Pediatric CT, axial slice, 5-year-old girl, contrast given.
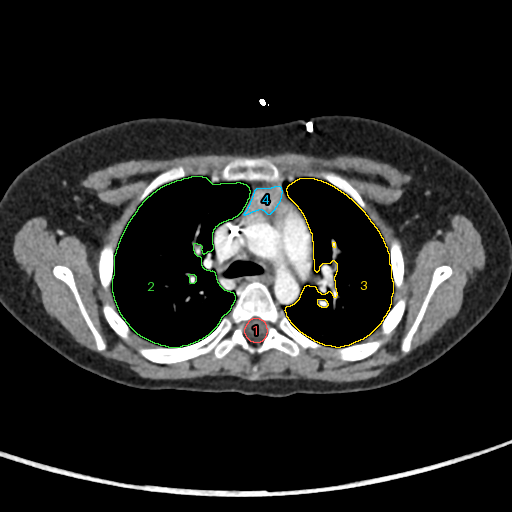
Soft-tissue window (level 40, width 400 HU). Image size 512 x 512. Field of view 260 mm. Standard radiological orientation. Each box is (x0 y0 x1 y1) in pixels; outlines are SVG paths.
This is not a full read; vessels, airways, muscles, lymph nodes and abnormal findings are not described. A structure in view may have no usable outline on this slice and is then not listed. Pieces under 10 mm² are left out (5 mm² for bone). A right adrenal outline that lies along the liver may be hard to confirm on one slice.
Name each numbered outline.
1: spinal canal
2: right lung
3: left lung
4: thymus
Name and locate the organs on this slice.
- Spinal canal: (244 318 267 342)
- Right lung: outline M191 176L206 177L213 184L240 182L249 187L250 193L237 216L215 227L211 251L203 254L202 247L193 244L202 266L214 271L219 284L234 293L235 300L230 310L202 339L180 347H168L137 334L120 314L112 292L114 255L128 222L142 202L160 187Z
- Left lung: outline M299 178L321 180L351 198L377 228L389 253L393 281L389 310L369 335L349 345L335 347L314 341L290 322L284 310L299 298L306 285L315 286L322 294L328 291L334 297L337 294L334 280L337 264L333 260L323 263L317 272L314 270L312 234L303 214L287 195V186Z
- Thymus: (243 186 282 215)
- Esophagus: (246 276 270 283)
- Skeleton: outline M56 266H64L71 272L77 294L79 296L83 308L104 345L102 349L98 348L96 338L80 309L73 291L63 280L54 275L53 269Z; (99 249 112 286); (104 306 127 337); outline M180 168L183 171V175L159 183L143 197L142 196L145 190L158 177L166 173L176 171Z; outline M224 320L229 322V328L217 343L211 349L204 353L182 361L171 363H161L152 361L142 353V350L161 348H182L195 344L209 336Z; (215 329 248 357); (223 159 278 181); (233 282 277 321); outline M271 328H273L280 335L287 338L297 346L298 352L296 355H292L275 347H270L259 351Z; outline M284 318L294 329L315 343L316 346L304 347L282 329L280 323Z; outline M327 176H334L345 181L356 191L363 205L360 204L349 192L330 181L327 178Z; (341 342 379 360); (383 301 404 333); (391 245 403 285); outline M441 266H448L452 272L435 288L430 296L422 318L411 337L409 348L405 351L403 349L404 340L412 328L426 299L432 282L433 274L435 270Z
- Outer skin contour: outline M323 115H351L377 120L433 146L478 181L510 228V287L466 336L415 373L375 389L330 394L262 396L136 388L76 365L1 308V192L28 166L56 148L100 128L140 118H176L246 127Z